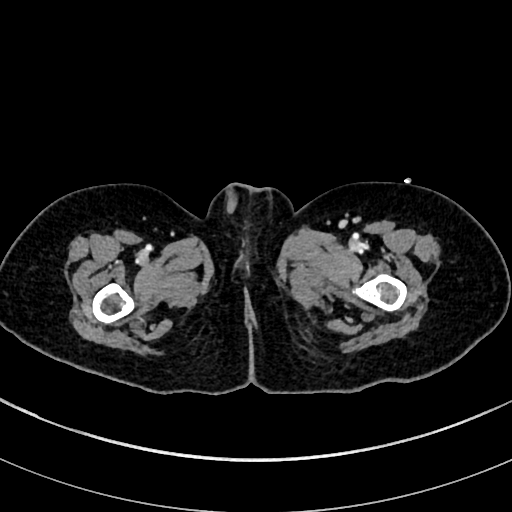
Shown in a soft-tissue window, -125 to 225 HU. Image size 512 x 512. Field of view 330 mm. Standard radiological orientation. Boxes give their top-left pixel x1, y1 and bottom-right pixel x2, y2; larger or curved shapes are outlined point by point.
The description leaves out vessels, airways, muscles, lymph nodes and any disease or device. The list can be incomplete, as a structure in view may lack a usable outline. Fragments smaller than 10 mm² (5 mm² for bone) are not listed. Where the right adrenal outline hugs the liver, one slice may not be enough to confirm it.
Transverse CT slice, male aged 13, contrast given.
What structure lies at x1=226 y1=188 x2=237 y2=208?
Gonad (testis).
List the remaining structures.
Skeleton: x1=92 y1=283 x2=134 y2=322; x1=355 y1=274 x2=406 y2=310
Outer skin contour: outline [356, 182, 403, 185, 412, 182, 448, 197, 484, 228, 510, 268, 508, 312, 461, 358, 429, 377, 410, 383, 383, 383, 352, 393, 272, 393, 257, 387, 217, 394, 152, 393, 52, 359, 1, 328, 1, 256, 43, 209, 70, 192, 103, 184, 141, 184, 159, 190, 191, 212, 200, 213, 221, 190, 236, 183, 273, 188, 294, 203, 304, 204, 328, 190]